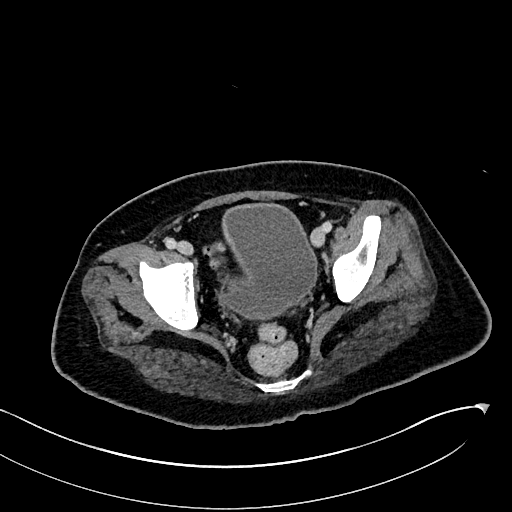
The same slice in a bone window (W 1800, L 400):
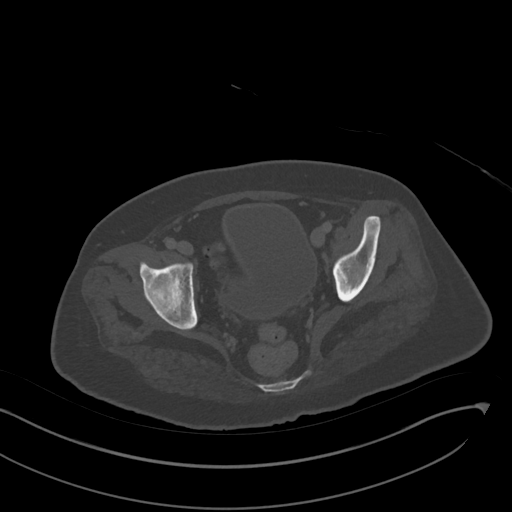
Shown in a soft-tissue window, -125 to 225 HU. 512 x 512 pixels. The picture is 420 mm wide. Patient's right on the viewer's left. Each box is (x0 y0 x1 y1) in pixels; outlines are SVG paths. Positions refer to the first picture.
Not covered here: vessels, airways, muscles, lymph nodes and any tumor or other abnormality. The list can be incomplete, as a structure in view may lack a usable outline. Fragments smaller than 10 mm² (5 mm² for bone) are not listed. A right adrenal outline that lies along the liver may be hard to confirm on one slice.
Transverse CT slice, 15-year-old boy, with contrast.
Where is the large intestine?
Outline M217 238H219L226 247L227 249L225 254L230 259V262L228 265L221 269H212L209 265V261L203 256L202 246L209 244Z; outline M268 321H273L278 325L284 326L286 328V338L280 343L273 345L259 339L257 335V327L261 323Z.
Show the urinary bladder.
Outline M251 203H274L289 209L301 224L317 263L316 279L308 293L287 310L262 319L243 317L223 306L218 299L217 273L238 266L222 232V215L231 207Z.
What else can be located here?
Rectum: outline M288 339L294 340L298 349L297 357L288 369L275 377H269L258 373L252 368L247 358L248 351L252 345L257 343H265L276 347Z
Skeleton: outline M141 262H145L154 268L165 267L173 263L183 264L188 262L193 265L192 281L197 322L192 328L183 330L174 327L156 313L144 295L139 273Z; outline M306 371H309V373H307L290 389H284L280 391H264L257 385L274 384L283 381L294 380Z; outline M370 215H376L380 219V232L374 266L360 292L351 300L347 302L342 301L336 291L332 269L338 258L356 248L362 236L364 220Z
Outer skin contour: outline M272 160H309L362 168L388 176L410 190L485 302L491 318L486 341L471 355L406 383L371 393L337 409L263 427L195 429L177 425L99 399L62 376L51 355L54 320L82 247L95 226L122 204L170 180L206 170Z